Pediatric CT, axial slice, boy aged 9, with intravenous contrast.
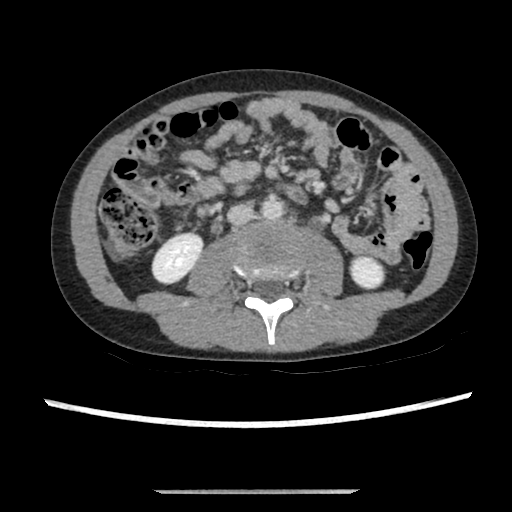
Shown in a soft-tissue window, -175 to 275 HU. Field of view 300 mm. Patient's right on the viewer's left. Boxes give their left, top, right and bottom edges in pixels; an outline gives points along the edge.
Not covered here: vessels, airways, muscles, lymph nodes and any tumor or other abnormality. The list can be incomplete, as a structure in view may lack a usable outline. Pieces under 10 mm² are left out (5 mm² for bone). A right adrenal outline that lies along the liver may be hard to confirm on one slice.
Outlined structures:
The small intestine is at outline (267, 96) (295, 99) (302, 109) (311, 110) (329, 124) (345, 116) (359, 118) (371, 133) (374, 144) (366, 153) (354, 153) (361, 165) (356, 181) (341, 190) (330, 185) (340, 169) (341, 146) (329, 148) (327, 167) (323, 169) (316, 164) (312, 154) (300, 149) (306, 134) (301, 128) (295, 128) (284, 114) (276, 114) (270, 119) (275, 132) (270, 135) (261, 131) (257, 121) (244, 112) (240, 117) (253, 128) (250, 137) (239, 145) (232, 135) (217, 149) (219, 163) (214, 169) (186, 167) (179, 163) (177, 156) (181, 150) (199, 148) (222, 125) (221, 120) (203, 127) (192, 136) (176, 137) (166, 133) (167, 143) (160, 151) (159, 162) (156, 165) (143, 163) (138, 169) (142, 176) (159, 174) (168, 184) (174, 185) (186, 179) (194, 182) (214, 174) (227, 160) (253, 158) (260, 162) (261, 170) (243, 195) (220, 194) (186, 205) (154, 209) (112, 177) (116, 158) (155, 119) (221, 100) (232, 100) (241, 106) (249, 100); left=264, top=164, right=279, bottom=179; left=275, top=182, right=309, bottom=204; outline (386, 145) (397, 147) (403, 159) (409, 161) (420, 173) (422, 193) (431, 219) (430, 229) (420, 228) (413, 235) (403, 238) (399, 246) (401, 260) (393, 265) (368, 253) (351, 254) (331, 230) (332, 220) (338, 212) (349, 216) (347, 230) (351, 234) (367, 236) (377, 228) (381, 220) (380, 187) (391, 172) (379, 168) (376, 161) (380, 150). The large intestine is at outline (112, 186) (121, 188) (145, 205) (153, 212) (158, 221) (158, 232) (153, 242) (146, 249) (131, 257) (123, 257) (118, 254) (108, 239) (98, 216) (100, 197) (107, 188); left=402, top=230, right=433, bottom=272. The right kidney is at left=151, top=232, right=203, bottom=284. The left kidney is at left=349, top=255, right=385, bottom=289. Bones: left=235, top=267, right=244, bottom=275; outline (247, 297) (257, 297) (268, 304) (271, 304) (280, 298) (285, 297) (288, 297) (292, 301) (293, 305) (288, 310) (282, 312) (278, 316) (274, 329) (274, 342) (272, 344) (268, 342) (267, 329) (261, 314) (256, 309) (249, 308) (245, 304) (245, 300). Skin surface: outline (251, 68) (315, 74) (373, 96) (417, 125) (452, 162) (473, 209) (477, 254) (472, 277) (463, 296) (435, 325) (406, 341) (354, 355) (294, 363) (210, 361) (153, 355) (121, 347) (92, 330) (71, 309) (54, 274) (50, 235) (58, 192) (78, 155) (114, 118) (144, 98) (196, 76).